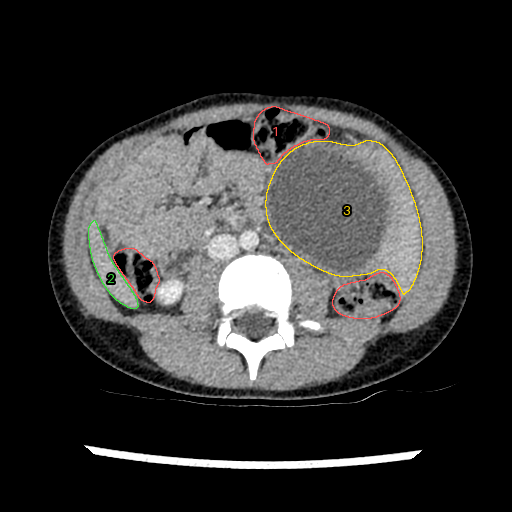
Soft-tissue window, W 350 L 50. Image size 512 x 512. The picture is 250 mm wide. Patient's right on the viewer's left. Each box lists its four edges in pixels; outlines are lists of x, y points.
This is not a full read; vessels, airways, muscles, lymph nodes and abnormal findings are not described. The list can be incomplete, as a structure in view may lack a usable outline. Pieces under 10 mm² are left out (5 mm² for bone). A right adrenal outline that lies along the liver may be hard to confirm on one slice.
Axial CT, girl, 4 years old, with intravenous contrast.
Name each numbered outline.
1: large intestine
2: liver
3: spleen
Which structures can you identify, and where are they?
Liver: outline (93, 220) (95, 220) (97, 224) (112, 262) (137, 299) (138, 306) (136, 308) (127, 307) (116, 300) (106, 289) (96, 271) (92, 261) (88, 239) (88, 227); 4.0 cm². Spleen at outline (365, 140) (379, 142) (392, 154) (417, 209) (422, 236) (421, 260) (413, 284) (404, 294) (393, 276) (384, 269) (339, 276) (311, 265) (278, 239) (267, 219) (265, 200) (268, 185) (276, 167) (290, 151) (313, 141) (354, 145); 42.1 cm². The duodenum is at outline (196, 239) (204, 240) (207, 242) (204, 251) (198, 259) (181, 275) (173, 278) (163, 277) (159, 273) (160, 266) (163, 262) (176, 250); 2.5 cm². Small intestine: outline (245, 117) (253, 118) (253, 146) (269, 170) (263, 227) (219, 230) (212, 225) (200, 237) (184, 242) (160, 261) (148, 257) (134, 246) (109, 251) (96, 219) (96, 206) (137, 154) (165, 134) (181, 133) (199, 124); 39.8 cm². Large intestine at left=113, top=248, right=159, bottom=302; outline (271, 106) (327, 124) (329, 127) (328, 136) (324, 139) (311, 139) (295, 145) (285, 152) (277, 162) (266, 164) (254, 144) (253, 128) (258, 114); left=332, top=272, right=400, bottom=318; 15.8 cm². The right kidney is at left=156, top=280, right=184, bottom=307; 1.5 cm². Bones at outline (247, 255) (268, 256) (283, 266) (291, 287) (286, 321) (293, 329) (293, 344) (266, 352) (259, 361) (256, 376) (252, 380) (245, 356) (225, 343) (218, 343) (219, 329) (225, 318) (230, 318) (230, 333) (238, 334) (251, 342) (257, 343) (278, 332) (278, 315) (255, 303) (224, 313) (224, 303) (218, 292) (221, 275) (234, 260); left=301, top=321, right=319, bottom=329. Skin surface: outline (227, 92) (314, 95) (359, 104) (404, 132) (447, 175) (457, 192) (469, 227) (471, 277) (456, 321) (439, 345) (421, 361) (386, 381) (334, 397) (297, 401) (212, 399) (167, 391) (131, 377) (97, 357) (75, 335) (58, 305) (48, 268) (52, 215) (70, 176) (97, 146) (118, 132) (180, 104).